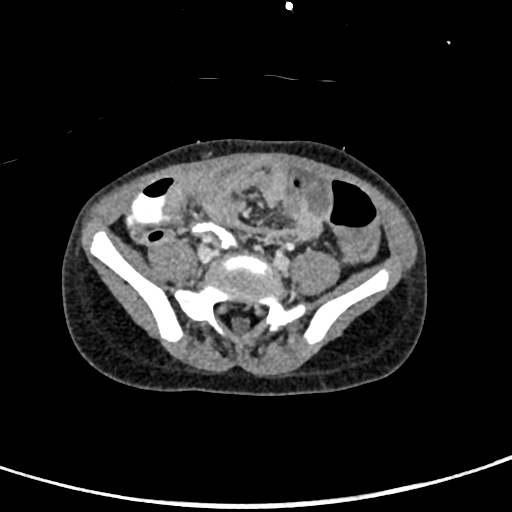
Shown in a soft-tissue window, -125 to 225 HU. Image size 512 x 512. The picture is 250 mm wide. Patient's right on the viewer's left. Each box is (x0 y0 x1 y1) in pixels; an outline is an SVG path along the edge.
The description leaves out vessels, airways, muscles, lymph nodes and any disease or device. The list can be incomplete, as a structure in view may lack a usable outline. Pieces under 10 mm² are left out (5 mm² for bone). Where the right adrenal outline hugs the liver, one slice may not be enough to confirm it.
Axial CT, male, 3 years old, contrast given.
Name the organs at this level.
Small intestine and large intestine.
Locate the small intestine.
Outline M246 159L296 163L327 178L330 205L315 239H280L233 230L231 233L237 247L220 249L209 233H195L190 229V215L179 225H162L167 197L176 183V173Z; about 27.3 cm² on this slice.
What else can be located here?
- Large intestine: outline M169 175H172L175 181L166 196L167 203L162 211L160 226L172 229L175 235L166 243L160 245L139 244L128 233L126 208L131 199L144 185Z; outline M333 178L357 184L369 194L377 207L380 220V244L375 256L367 263H346L341 258L340 246L328 222V214L332 205L330 183Z; about 14.1 cm² on this slice
- Skeleton: outline M99 232L106 235L116 251L134 270L162 291L181 330V335L178 339L170 341L161 335L150 307L139 292L91 251L94 237Z; outline M208 287L215 288L224 293L226 296L225 299L216 302L212 307L213 316L218 328L207 320L192 318L182 308L176 297V293L181 290L199 293Z; outline M239 256L255 258L265 265V269L261 273H256L243 267L230 269L226 266V262L228 260Z; outline M266 298H273L286 311L299 306L303 308V311L294 319L273 328L267 321L269 306L263 301Z; outline M382 270L387 274V281L382 289L348 306L331 323L324 335L318 341L311 343L307 340L305 336L306 331L315 314L322 306L357 288Z
- Outer skin contour: outline M226 138L307 140L338 148L374 170L403 199L423 239L427 303L415 346L394 371L369 383L327 393L234 395L185 390L154 391L108 377L95 369L76 348L62 304V264L72 227L83 206L119 176L165 152L194 142Z